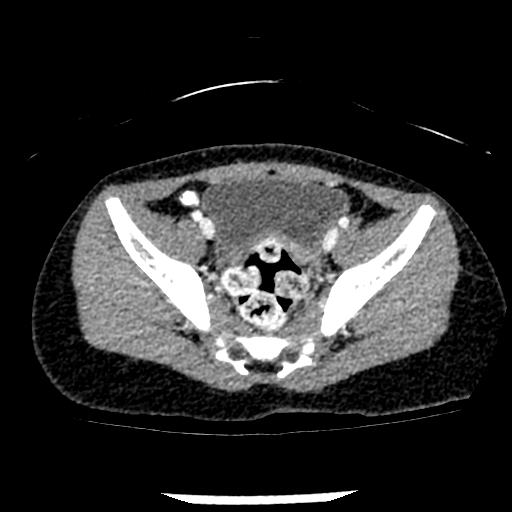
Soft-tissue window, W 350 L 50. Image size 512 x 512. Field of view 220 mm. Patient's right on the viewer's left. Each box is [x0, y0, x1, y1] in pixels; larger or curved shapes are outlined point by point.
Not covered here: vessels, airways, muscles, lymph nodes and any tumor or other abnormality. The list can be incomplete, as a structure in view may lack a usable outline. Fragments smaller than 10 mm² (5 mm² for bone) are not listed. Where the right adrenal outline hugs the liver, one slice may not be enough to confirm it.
Axial CT image, 3-year-old female, IV and oral contrast given.
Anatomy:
Large intestine: [179, 188, 200, 207]
Urinary bladder: outline 265,176 336,188 346,194 346,208 323,233 315,252 307,251 277,234 263,236 237,253 227,253 218,247 214,225 205,209 206,192 217,183
Rectum: outline 265,238 275,238 294,251 306,264 312,280 309,293 287,322 272,334 259,331 242,317 220,284 220,277 227,265
Skeleton: outline 111,198 119,200 136,227 156,248 187,266 197,276 209,315 209,325 206,329 197,327 129,255 116,232 106,206; [217, 350, 228, 360]; [233, 361, 245, 373]; [241, 336, 286, 358]; outline 308,342 310,342 313,346 309,354 310,362 307,365 296,367 287,374 280,376 279,374 284,365 286,363 295,363 301,356 303,349; outline 422,206 429,206 434,212 433,217 407,262 342,326 331,334 325,334 322,331 322,317 324,305 333,286 346,272 366,265 391,245
Outer skin contour: outline 248,143 299,144 346,154 419,182 456,210 484,249 505,297 505,312 492,351 467,394 438,407 388,416 288,413 246,422 207,422 96,411 69,400 50,383 33,349 32,300 46,255 84,196 100,180 129,166 209,146